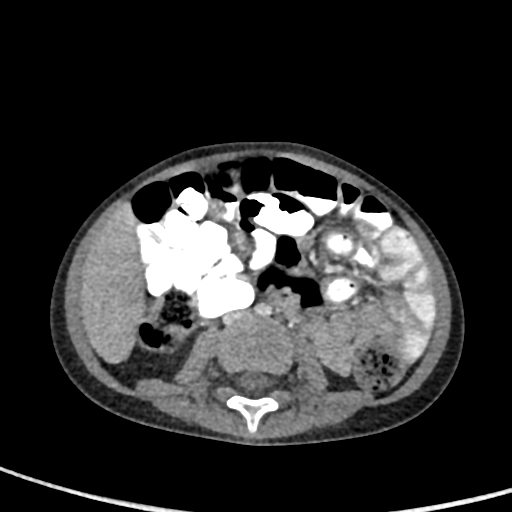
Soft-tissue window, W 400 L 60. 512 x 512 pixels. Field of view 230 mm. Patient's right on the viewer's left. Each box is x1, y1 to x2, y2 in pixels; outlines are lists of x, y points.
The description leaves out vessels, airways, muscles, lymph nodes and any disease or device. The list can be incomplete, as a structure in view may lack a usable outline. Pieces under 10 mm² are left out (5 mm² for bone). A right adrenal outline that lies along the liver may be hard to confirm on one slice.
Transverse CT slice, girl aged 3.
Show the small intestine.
Outline [259, 153, 290, 156, 341, 176, 385, 201, 392, 209, 395, 221, 412, 234, 428, 269, 436, 311, 429, 340, 409, 367, 395, 346, 374, 340, 363, 343, 353, 353, 350, 377, 345, 378, 328, 368, 316, 348, 296, 329, 299, 320, 325, 308, 322, 281, 275, 262, 263, 266, 253, 276, 251, 284, 255, 301, 251, 305, 216, 317, 198, 317, 193, 296, 178, 288, 148, 297, 131, 193, 150, 180].
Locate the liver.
Outline [125, 200, 130, 207, 141, 265, 143, 303, 127, 357, 118, 363, 110, 363, 96, 352, 82, 325, 79, 278, 82, 263, 97, 232].
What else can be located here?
- Large intestine: outline [174, 289, 188, 294, 193, 299, 195, 307, 193, 328, 188, 336, 176, 345, 159, 353, 152, 353, 138, 345, 135, 340, 138, 323, 144, 311, 145, 300, 161, 297]; outline [271, 264, 277, 264, 317, 279, 323, 288, 325, 300, 323, 308, 310, 315, 297, 317, 275, 303, 266, 301, 256, 291, 253, 282, 256, 274]; x1=352 y1=343 x2=405 y2=392
- Bones: outline [234, 396, 240, 396, 251, 400, 270, 398, 276, 402, 277, 406, 274, 409, 265, 412, 259, 418, 256, 427, 253, 430, 251, 430, 248, 427, 248, 423, 244, 415, 239, 410, 228, 405, 229, 399]
- Skin surface: outline [227, 143, 295, 144, 335, 156, 403, 199, 431, 229, 451, 264, 459, 287, 463, 306, 463, 344, 448, 384, 421, 413, 393, 428, 360, 437, 295, 445, 241, 445, 175, 433, 128, 420, 93, 402, 71, 381, 54, 349, 50, 301, 58, 267, 76, 231, 110, 194, 160, 162, 194, 148]